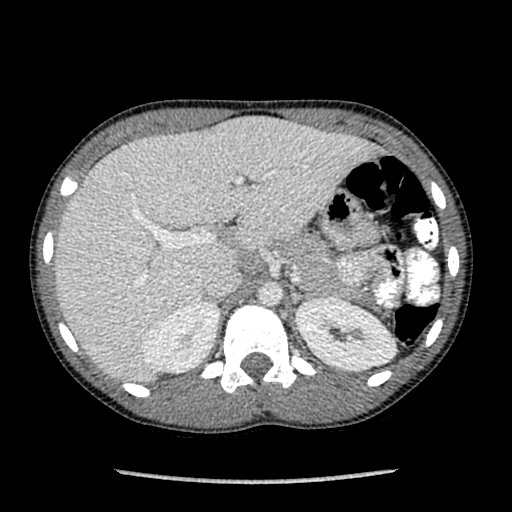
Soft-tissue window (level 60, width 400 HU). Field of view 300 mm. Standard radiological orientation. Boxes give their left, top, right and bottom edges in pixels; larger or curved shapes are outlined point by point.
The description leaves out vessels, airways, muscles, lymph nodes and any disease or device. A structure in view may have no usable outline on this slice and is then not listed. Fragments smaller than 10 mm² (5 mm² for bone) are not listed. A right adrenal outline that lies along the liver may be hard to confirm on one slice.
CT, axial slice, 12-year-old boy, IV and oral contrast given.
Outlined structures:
The spinal canal is at left=242, top=353, right=271, bottom=375. Liver: outline (241, 115) (271, 116) (365, 138) (386, 151) (352, 166) (300, 230) (244, 255) (239, 261) (241, 282) (229, 296) (185, 303) (154, 325) (139, 348) (145, 365) (158, 375) (154, 384) (116, 379) (102, 370) (82, 347) (60, 305) (55, 284) (55, 253) (66, 210) (90, 170) (125, 144) (153, 136) (188, 133). The stomach is at outline (339, 187) (346, 190) (359, 202) (377, 227) (380, 237) (373, 245) (337, 248) (321, 230) (318, 222) (320, 210) (330, 195). The pancreas is at outline (303, 232) (312, 232) (322, 240) (335, 277) (343, 285) (359, 291) (365, 299) (366, 303) (364, 305) (336, 295) (308, 295) (302, 289) (299, 266) (283, 254) (283, 249) (291, 239). Small intestine at outline (384, 243) (393, 244) (402, 252) (417, 246) (432, 256) (439, 269) (436, 301) (417, 303) (407, 299) (402, 292) (397, 304) (381, 307) (371, 301) (362, 289) (337, 275) (333, 261) (339, 254). Large intestine at outline (386, 153) (396, 155) (413, 172) (429, 198) (439, 236) (438, 244) (432, 250) (402, 231) (391, 212) (372, 211) (344, 185) (347, 174) (353, 168); left=393, top=302, right=439, bottom=347. Right kidney at outline (199, 301) (215, 304) (221, 313) (217, 333) (207, 356) (195, 367) (180, 373) (163, 372) (152, 368) (143, 355) (143, 348) (149, 336) (169, 315). The left kidney is at outline (320, 297) (346, 300) (374, 316) (393, 338) (397, 347) (395, 357) (377, 367) (357, 372) (336, 369) (322, 361) (307, 346) (295, 321) (295, 313) (301, 303). The bones are at left=43, top=234, right=53, bottom=260; left=60, top=325, right=77, bottom=350; left=61, top=178, right=76, bottom=195; left=124, top=384, right=148, bottom=397; outline (244, 306) (260, 306) (271, 311) (279, 319) (285, 333) (288, 355) (291, 358) (296, 354) (306, 361) (312, 367) (313, 373) (308, 375) (294, 369) (295, 378) (286, 387) (276, 381) (266, 381) (264, 377) (273, 362) (266, 354) (252, 351) (240, 362) (240, 367) (251, 379) (249, 383) (239, 385) (229, 392) (222, 386) (218, 375) (204, 377) (202, 374) (207, 365) (223, 363) (226, 360) (224, 338) (228, 321); left=368, top=371, right=390, bottom=385; left=426, top=320, right=441, bottom=344; left=432, top=184, right=445, bottom=207; left=448, top=248, right=459, bottom=274. Skin surface: outline (185, 98) (319, 98) (367, 104) (406, 126) (428, 148) (451, 179) (465, 209) (471, 233) (473, 267) (467, 308) (459, 331) (440, 362) (385, 411) (354, 425) (327, 430) (263, 426) (219, 436) (171, 431) (136, 423) (119, 415) (83, 388) (54, 354) (38, 319) (29, 271) (32, 225) (49, 180) (72, 149) (106, 119) (139, 104).